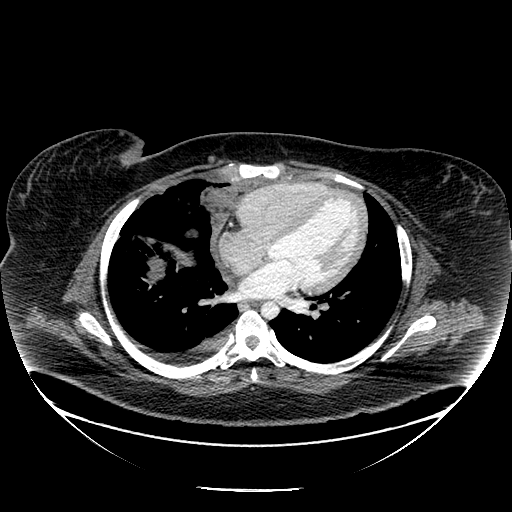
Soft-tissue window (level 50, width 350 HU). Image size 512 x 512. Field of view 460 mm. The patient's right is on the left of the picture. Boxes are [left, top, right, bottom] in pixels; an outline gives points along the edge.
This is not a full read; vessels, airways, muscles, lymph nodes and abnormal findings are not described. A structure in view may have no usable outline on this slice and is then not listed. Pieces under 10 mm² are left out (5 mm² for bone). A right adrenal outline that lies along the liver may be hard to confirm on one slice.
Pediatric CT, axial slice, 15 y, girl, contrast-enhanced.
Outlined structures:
Spinal canal: outline 249,335 254,335 258,337 260,340 259,344 254,348 248,347 244,342 245,337
Right lung: outline 188,180 201,180 206,184 198,196 198,206 209,216 208,249 226,286 212,297 201,297 196,304 211,308 217,304 233,304 237,315 219,331 206,335 191,347 161,351 134,338 118,318 109,293 109,264 121,230 132,214 149,198 162,195 169,188 with a hole 189,200 194,204 189,208 186,205 with a hole 189,227 199,230 200,236 196,240 182,236 with a hole 137,233 172,241 185,249 191,248 199,263 195,268 184,268 178,273 169,268 166,277 148,290 147,284 140,279 147,269 144,261 147,249 139,240 132,239 with a hole 185,306 189,309 183,314 181,309; [155, 245, 160, 253]
Left lung: outline 366,195 382,207 394,228 400,255 397,300 383,327 355,353 335,361 305,359 289,351 277,339 271,321 283,310 317,320 330,309 332,290 359,262 367,246 369,209 with a hole 347,289 351,292 344,300 335,298
Heart: outline 295,180 346,189 362,199 367,216 362,250 342,278 321,293 280,298 246,294 230,278 219,256 217,243 224,219 232,205 247,192 264,185
Right breast: outline 107,128 137,136 143,143 142,159 159,170 161,175 127,196 84,246 69,257 47,264 19,255 12,248 6,231 8,197 18,173 35,155 54,143 79,132
Left breast: outline 337,145 427,150 467,160 486,171 502,191 509,218 511,271 507,283 499,289 492,289 474,277 401,199 342,165 336,153
Bones: outline 83,313 89,314 94,318 100,327 107,334 111,343 110,345 88,330 82,324 80,317; outline 133,200 137,200 138,202 118,232 118,235 113,243 109,254 104,278 101,279 101,251 106,232 117,214; outline 105,300 114,323 140,352 157,362 177,368 193,366 214,356 227,344 231,334 236,335 236,325 248,310 254,311 261,318 268,331 273,331 276,340 284,349 314,364 330,365 342,362 376,343 387,332 387,335 364,360 338,373 310,371 287,361 280,366 267,357 260,356 255,360 241,357 225,369 218,364 193,376 176,378 161,375 145,367 126,350 109,321 with a hole 251,334 260,340 253,350 244,341; outline 242,165 256,167 275,166 278,169 278,174 275,177 267,177 262,173 253,177 243,177 240,172 240,167; [251, 369, 257, 380]; outline 337,174 359,184 361,187 337,181 335,179; outline 426,315 433,317 436,321 436,324 429,330 418,330 413,332 391,355 383,360 383,356 399,343 405,336 410,326 418,319; outline 399,226 406,233 410,244 412,265 410,278 408,280 403,278 402,273 398,236
Skin surface: outline 106,128 132,132 150,153 208,134 278,132 371,148 422,148 451,154 479,166 502,190 511,224 511,287 489,361 473,384 453,400 438,420 431,423 419,421 397,430 331,443 275,448 191,445 118,432 66,417 54,406 47,389 26,368 9,323 0,272 0,260 9,243 8,232 5,231 6,207 20,169 36,155 79,131